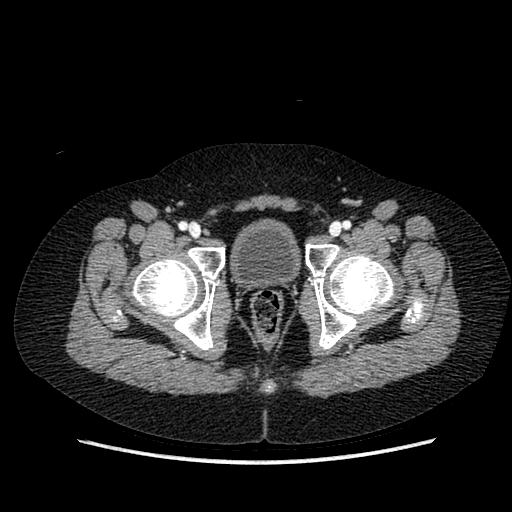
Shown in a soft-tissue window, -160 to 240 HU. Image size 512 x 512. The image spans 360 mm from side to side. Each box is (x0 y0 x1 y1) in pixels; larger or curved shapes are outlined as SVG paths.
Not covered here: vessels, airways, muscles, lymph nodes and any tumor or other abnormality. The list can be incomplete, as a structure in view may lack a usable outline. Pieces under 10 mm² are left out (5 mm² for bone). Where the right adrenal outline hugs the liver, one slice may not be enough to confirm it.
Axial CT image, male, 13 years old, IV and oral contrast given.
Structures:
Right femoral head at (108 306 121 319); outline M165 259L184 264L193 274L197 286L195 298L191 304L184 311L175 315H163L152 311L144 307L133 294L134 284L139 274L150 264Z. The urinary bladder is at outline M262 218H274L289 226L301 255L299 272L295 279L283 284L239 286L230 270V255L234 240L243 228Z. The rectum is at (250 288 284 346). Left femoral head: outline M353 256H362L377 262L387 272L392 283V292L388 299L364 313H355L339 306L329 289L330 276L334 269L340 262Z; (406 300 425 318). Other bones at outline M208 247L222 248L224 250V263L214 279L216 285L213 291L209 315V330L212 344L207 349H203L178 330L174 324L180 318L197 309L205 298V277L188 252L193 248Z; outline M308 244H332L337 247L338 250L334 259L325 268L320 277L323 279V295L332 307L351 316L355 320V325L328 348L320 344L322 321L316 291L313 285L315 277L306 263V246Z. Skin surface at outline M246 142L310 144L333 150L383 176L441 194L479 223L510 271V295L487 363L470 385L413 419L359 437L297 446L271 443L200 445L146 435L109 421L74 402L28 367L14 335V310L26 269L54 224L75 204L96 192L147 178L202 148Z.